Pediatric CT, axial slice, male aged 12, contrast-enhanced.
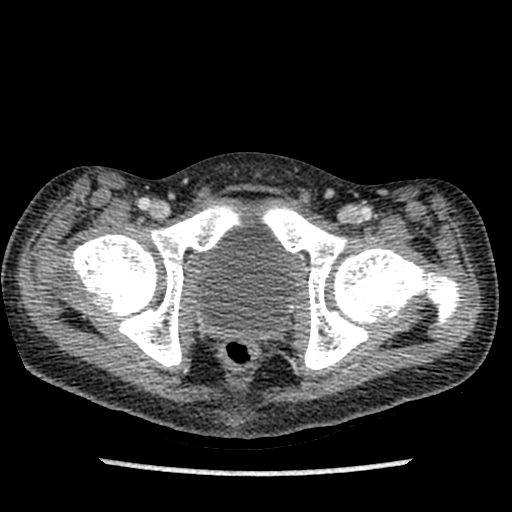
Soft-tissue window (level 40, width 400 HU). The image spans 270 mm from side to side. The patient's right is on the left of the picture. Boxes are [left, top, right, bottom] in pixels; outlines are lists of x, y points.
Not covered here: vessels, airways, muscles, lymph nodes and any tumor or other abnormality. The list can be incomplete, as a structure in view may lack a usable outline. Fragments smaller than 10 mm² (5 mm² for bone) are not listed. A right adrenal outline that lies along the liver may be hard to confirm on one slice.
On this slice:
| Label | Position |
|---|---|
| Urinary bladder | outline 244,219 257,220 274,233 293,274 291,317 278,330 261,337 232,337 208,331 196,314 196,281 205,257 231,228 |
| Rectum | outline 231,339 252,340 259,346 261,350 260,358 245,373 240,375 235,375 229,371 222,360 219,352 221,344 |
| Right proximal femur | outline 111,234 128,237 139,244 151,256 156,270 155,288 149,302 138,311 124,315 110,315 99,309 70,264 72,254 80,246 |
| Left proximal femur | outline 369,249 387,250 426,273 435,272 450,278 459,290 455,310 440,323 438,306 422,291 383,322 364,324 349,317 336,298 336,276 350,257 |
| Other bones | outline 216,206 229,208 237,215 238,222 228,228 210,248 200,251 187,246 180,259 168,258 172,262 179,262 183,276 177,317 181,360 176,365 165,366 122,333 119,330 120,324 149,309 157,310 164,300 167,272 152,232 169,228; outline 276,208 291,210 326,233 345,240 343,248 330,265 324,282 323,300 329,312 337,312 349,323 363,328 367,338 334,364 320,369 308,367 304,357 311,327 308,281 311,269 320,268 324,263 313,263 306,249 292,252 285,248 263,218 271,209 |
| Outer skin contour | outline 232,152 286,156 362,184 431,178 460,189 481,216 498,283 498,315 493,340 475,372 456,387 431,397 339,425 257,440 211,438 162,427 96,405 33,374 18,350 1,300 0,265 1,251 35,194 57,175 81,166 104,166 156,178 206,158 |